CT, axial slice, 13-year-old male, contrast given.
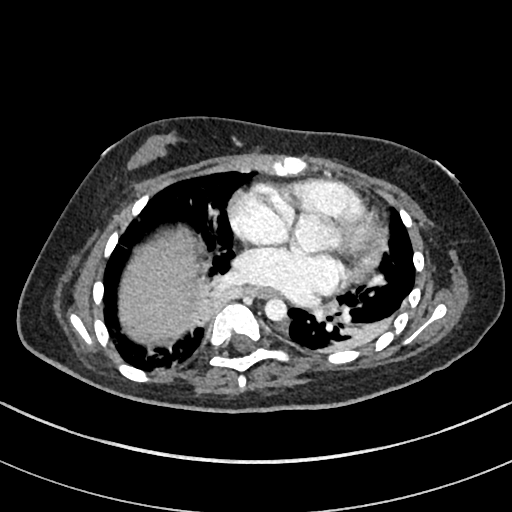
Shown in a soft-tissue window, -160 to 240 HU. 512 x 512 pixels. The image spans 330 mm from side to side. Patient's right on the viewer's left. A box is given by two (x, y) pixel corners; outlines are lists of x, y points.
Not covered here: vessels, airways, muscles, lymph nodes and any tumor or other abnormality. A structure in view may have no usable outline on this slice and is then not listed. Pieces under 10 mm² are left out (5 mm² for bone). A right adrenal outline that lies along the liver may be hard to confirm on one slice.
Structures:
Right lung: outline (226, 172) (249, 176) (226, 199) (223, 208) (231, 230) (231, 245) (225, 247) (218, 240) (221, 210) (211, 201) (207, 203) (202, 228) (196, 228) (183, 218) (157, 222) (129, 247) (123, 246) (128, 253) (117, 277) (112, 300) (115, 304) (117, 326) (109, 325) (105, 314) (108, 306) (104, 292) (104, 275) (108, 261) (128, 227) (135, 221) (139, 223) (147, 204) (169, 186); outline (119, 333) (127, 340) (144, 350) (143, 359) (145, 361) (150, 359) (153, 363) (148, 368) (136, 366) (124, 358) (118, 347) (119, 342) (117, 335); (183, 333)-(200, 354)
Liver: outline (180, 228) (191, 233) (198, 256) (199, 294) (195, 311) (186, 328) (172, 339) (159, 343) (140, 342) (127, 332) (120, 318) (122, 279) (132, 257) (142, 246) (164, 232)
Heart: outline (278, 176) (321, 176) (341, 180) (369, 192) (382, 204) (388, 220) (386, 242) (375, 269) (363, 281) (335, 295) (308, 297) (278, 289) (256, 274) (232, 228) (228, 203) (247, 184)
Spinal canal: outline (236, 335) (244, 335) (250, 339) (251, 347) (247, 351) (240, 352) (233, 347) (232, 338)
Esophagus: (257, 287)-(276, 297)
Left lung: outline (292, 308) (305, 310) (311, 314) (319, 323) (322, 323) (324, 325) (324, 328) (328, 332) (336, 329) (341, 337) (340, 339) (332, 341) (323, 347) (314, 349) (295, 342) (289, 334) (290, 317) (288, 312); outline (393, 212) (398, 214) (411, 243) (415, 272) (413, 286) (399, 307) (390, 315) (372, 322) (356, 322) (350, 314) (350, 308) (341, 303) (339, 298) (347, 293) (353, 294) (360, 288) (372, 288) (384, 283) (384, 276) (379, 267) (384, 254) (389, 249) (389, 222)
Skeleton: (70, 314)-(91, 343); (93, 282)-(103, 303); outline (97, 320) (102, 322) (107, 331) (108, 336) (105, 345) (102, 345) (100, 343) (95, 333) (94, 324); (104, 233)-(117, 256); outline (122, 365) (127, 365) (140, 370) (143, 372) (147, 379) (145, 381) (136, 381) (126, 377) (120, 371) (120, 366); (132, 196)-(147, 214); outline (260, 348) (268, 351) (282, 352) (285, 355) (286, 359) (279, 359) (276, 357) (265, 357) (254, 362) (242, 371) (233, 367) (228, 367) (224, 365) (212, 365) (210, 363) (210, 361) (216, 356) (228, 359) (242, 358) (245, 356) (249, 356); outline (234, 304) (245, 306) (251, 312) (258, 326) (259, 337) (254, 340) (248, 335) (244, 333) (238, 333) (233, 328) (231, 328) (229, 330) (230, 335) (221, 343) (215, 345) (212, 342) (212, 334) (216, 316) (227, 306); (238, 376)-(245, 386); outline (286, 158) (296, 158) (303, 162) (305, 165) (295, 173) (286, 173) (284, 175) (280, 175) (276, 172) (274, 165) (276, 163) (279, 163) (283, 166) (284, 160); outline (346, 350) (355, 351) (358, 354) (355, 358) (346, 362) (334, 363) (329, 360) (329, 357) (332, 354) (338, 351); (376, 332)-(393, 350); (394, 313)-(407, 333); (400, 210)-(411, 226); outline (440, 304) (443, 304) (445, 306) (445, 313) (440, 318) (428, 323) (411, 341) (405, 343) (405, 341) (432, 316) (434, 310); (408, 288)-(420, 307); (414, 252)-(423, 270)
Outer skin contour: outline (182, 116) (213, 116) (279, 128) (370, 136) (401, 144) (436, 161) (457, 179) (497, 248) (505, 294) (496, 320) (473, 348) (445, 368) (403, 389) (332, 409) (206, 413) (159, 407) (106, 393) (40, 360) (22, 342) (16, 315) (24, 284) (50, 232) (107, 148) (146, 124)